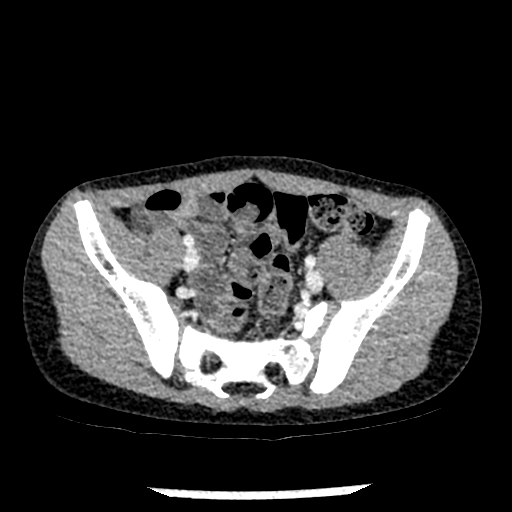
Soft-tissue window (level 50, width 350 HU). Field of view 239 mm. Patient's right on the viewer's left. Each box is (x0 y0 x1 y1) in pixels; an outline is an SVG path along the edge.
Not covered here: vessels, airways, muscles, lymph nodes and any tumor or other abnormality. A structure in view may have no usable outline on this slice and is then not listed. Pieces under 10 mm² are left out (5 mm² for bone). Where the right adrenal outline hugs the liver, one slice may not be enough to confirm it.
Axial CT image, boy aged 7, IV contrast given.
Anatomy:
The small bowel is at outline M170 187H222L225 190L221 212L229 228L230 241L220 259L223 280L219 296L205 324L200 321L194 304L196 292L187 284L189 272L196 269L202 260L193 236L172 223L162 224L146 233L138 230L132 221V208L140 200L157 190Z. The large bowel is at outline M249 182L291 194L335 193L347 196L371 212L375 225L365 237L309 225L299 251L292 257V285L286 310L274 318L264 317L259 311L256 286L243 326L231 333H220L210 327V321L236 248L234 227L226 219L224 203L230 189Z. The bone is at outline M81 200L90 203L107 246L120 266L130 276L157 286L166 297L178 323L173 367L166 377L151 364L123 299L85 252L74 207Z; outline M187 326L234 343H260L280 338L290 341L302 339L310 347L313 362L298 383L290 382L279 362L266 363L259 373L274 386L266 398L256 396L267 389L263 382L245 379L224 382L221 390L227 397H219L185 377L186 372L193 371L185 367L179 357L182 335Z with a hole M206 349L215 352L227 366L214 375L205 376L198 368L199 358Z; outline M322 302L327 304V309L323 317V321L321 325L317 328L315 333L311 337L306 338L303 333L306 315L313 307Z; outline M416 209L430 219L425 228L417 267L372 322L344 378L326 393L313 391L310 385L317 371L321 340L332 318L340 310L343 301L363 299L374 293L384 282L400 250L408 216Z. Body surface (skin) at outline M226 155L308 159L415 188L441 206L469 250L481 293V322L475 347L462 371L442 392L407 409L352 421L311 426L244 427L178 423L121 413L69 398L42 378L25 338L22 283L32 240L52 206L70 189L95 178Z.